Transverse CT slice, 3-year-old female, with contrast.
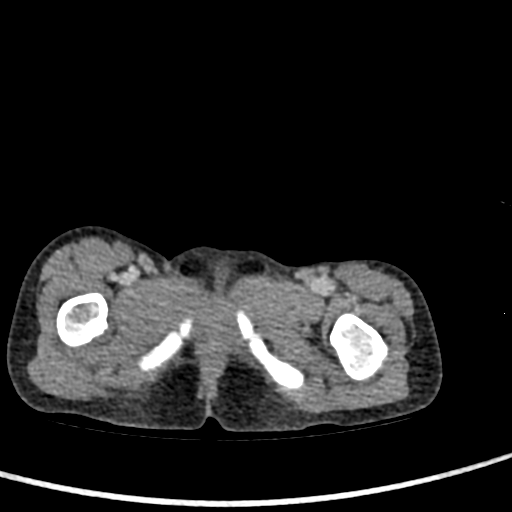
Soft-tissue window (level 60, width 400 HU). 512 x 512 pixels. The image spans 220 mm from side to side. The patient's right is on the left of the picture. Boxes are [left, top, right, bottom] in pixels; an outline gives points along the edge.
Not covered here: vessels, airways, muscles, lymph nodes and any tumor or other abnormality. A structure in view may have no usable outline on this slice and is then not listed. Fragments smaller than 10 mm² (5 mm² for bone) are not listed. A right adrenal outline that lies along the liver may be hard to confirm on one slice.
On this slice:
| Organ or tissue | Where |
|---|---|
| Upper right femur | [57, 293, 107, 345] |
| Upper left femur | [330, 314, 386, 379] |
| Remaining bones | outline 187,320 190,321 189,330 187,334 180,339 181,343 177,349 159,365 146,370 143,369 140,365 142,359 158,346 169,334 172,332 179,334 181,324; outline 239,312 242,312 249,320 253,333 258,336 266,350 276,359 288,364 302,375 303,380 299,387 287,388 273,378 265,366 253,353 249,344 250,339 243,336 237,320 237,315 |
| Body surface (skin) | outline 88,226 119,232 166,253 196,247 219,247 252,250 294,264 366,259 393,265 417,285 433,320 441,355 441,380 437,392 420,411 396,422 361,429 318,427 279,433 238,433 216,426 186,431 136,429 36,409 17,392 4,362 4,347 14,307 26,272 40,251 61,234 |